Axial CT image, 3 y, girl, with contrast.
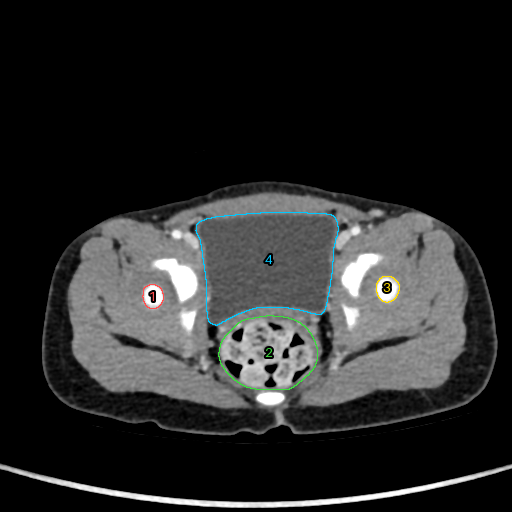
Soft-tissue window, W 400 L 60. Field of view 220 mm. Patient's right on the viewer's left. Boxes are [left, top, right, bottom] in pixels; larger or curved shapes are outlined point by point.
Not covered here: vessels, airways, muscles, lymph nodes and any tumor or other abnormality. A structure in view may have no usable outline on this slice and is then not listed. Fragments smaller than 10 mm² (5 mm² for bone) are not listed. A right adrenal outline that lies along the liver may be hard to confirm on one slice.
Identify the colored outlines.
1: upper right femur
2: rectum
3: upper left femur
4: bladder
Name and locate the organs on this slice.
Upper right femur: [142, 284, 163, 308]
Bladder: outline 260,212 326,213 335,217 338,231 325,309 321,314 315,314 287,307 257,307 217,325 212,324 207,318 206,280 196,224 215,216
Rectum: outline 266,315 288,317 300,322 311,333 317,347 317,360 313,369 289,389 246,387 234,380 219,360 220,343 238,322
Uterus with cervix: [239, 308, 294, 317]
Upper left femur: [376, 276, 399, 302]
Remaining bones: outline 165,258 171,258 178,263 188,267 193,272 197,284 191,296 182,299 178,295 170,275 165,270 158,267 157,262; [182, 312, 194, 327]; [259, 392, 281, 403]; outline 364,254 373,254 377,257 377,260 364,273 357,291 355,293 351,293 344,285 342,277 347,266; [345, 308, 356, 323]
Body surface (skin): outline 256,180 297,182 401,204 450,226 477,257 493,306 497,353 491,374 479,394 460,407 436,415 380,427 317,435 290,431 257,435 180,433 91,415 67,405 56,395 42,365 42,328 52,275 68,245 92,226 112,216